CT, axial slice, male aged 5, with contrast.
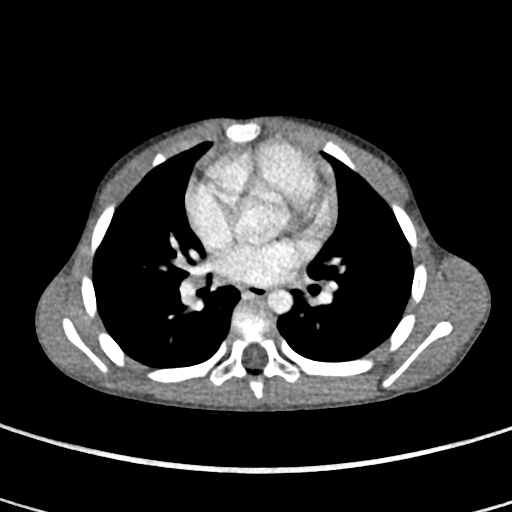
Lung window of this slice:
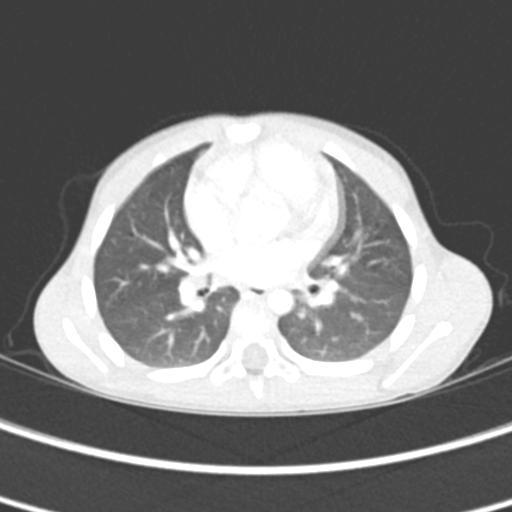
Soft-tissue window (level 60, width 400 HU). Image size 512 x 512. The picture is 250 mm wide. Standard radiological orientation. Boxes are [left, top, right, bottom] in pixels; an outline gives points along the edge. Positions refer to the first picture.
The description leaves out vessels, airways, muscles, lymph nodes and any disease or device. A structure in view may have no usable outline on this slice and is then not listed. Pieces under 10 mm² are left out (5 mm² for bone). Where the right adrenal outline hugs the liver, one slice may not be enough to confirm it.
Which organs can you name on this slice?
Vertebral canal, right lung, left lung, heart, thymus and esophagus.
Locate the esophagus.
At [242, 285, 267, 298].
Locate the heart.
Outline 269,137 296,142 330,166 335,185 336,216 321,246 296,276 284,284 260,286 225,275 212,266 189,222 185,196 193,181 227,148.
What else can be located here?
- Vertebral canal: [241, 345, 268, 368]
- Right lung: outline 204,143 209,145 193,163 183,192 187,225 203,251 201,254 193,247 184,251 174,233 168,232 167,240 174,255 168,257 166,263 158,263 156,268 166,272 173,266 185,273 177,286 179,301 184,307 165,318 172,320 179,315 201,312 207,297 226,286 232,286 239,293 239,298 231,308 225,336 209,357 189,365 148,365 130,356 106,328 94,288 94,258 116,211 140,183 155,168
- Left lung: outline 330,158 360,177 387,205 409,247 412,272 409,295 393,330 362,355 341,361 313,359 300,354 278,328 278,319 294,307 296,300 311,308 329,306 340,289 334,278 314,278 308,272 335,235 340,217 338,179 with a hole 333,255 342,255 348,265 341,276 333,266 322,263
- Thymus: outline 224,140 227,140 229,143 204,168 201,168 200,163 205,155
- Bone: outline 65,318 67,318 71,322 76,333 85,346 106,367 105,371 102,371 86,353 68,338 63,327 63,320; [81, 277, 95, 316]; outline 111,206 113,208 113,211 109,223 99,243 92,251 92,235 94,228 104,211; outline 103,333 107,334 121,350 123,354 122,365 118,365 115,363 102,349 99,341 99,336; outline 224,342 226,348 224,353 203,375 175,382 158,381 152,379 149,376 149,374 163,369 183,368 201,364 210,359 219,350; [153, 154, 164, 165]; outline 238,312 250,313 267,323 261,333 261,337 264,340 271,340 278,355 297,369 299,375 294,381 290,382 277,374 268,376 264,373 269,358 266,349 258,341 250,341 242,350 240,362 245,370 244,375 241,377 232,375 219,385 216,385 210,379 213,371 230,357 234,342 244,339 243,334 234,324 235,314; [227, 124, 258, 141]; [250, 381, 262, 397]; outline 283,340 295,353 309,360 328,363 367,360 371,362 371,366 365,371 347,376 310,374 304,371 295,361 285,354 282,350; [324, 142, 354, 168]; outline 442,321 446,321 451,325 451,331 448,334 438,337 430,342 388,386 385,386 383,383 392,374 396,372 427,338 433,329; outline 409,315 412,315 414,317 412,328 403,342 397,348 392,350 390,348 391,337 399,323 406,316; outline 395,205 406,214 412,223 416,236 415,246 413,246 410,243 404,234 394,212 393,207; [412, 266, 426, 301]
- Body surface (skin): outline 266,114 303,116 338,126 382,150 401,169 430,232 444,248 468,262 487,286 487,319 465,356 446,377 417,393 355,405 275,411 227,411 165,405 101,391 61,371 40,344 36,310 46,287 76,247 98,186 108,169 141,142 181,124 218,116